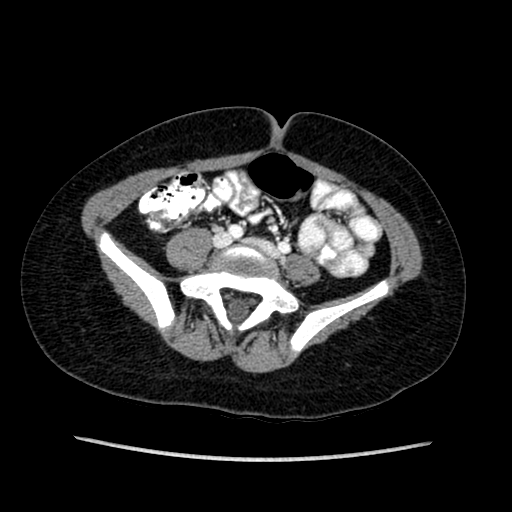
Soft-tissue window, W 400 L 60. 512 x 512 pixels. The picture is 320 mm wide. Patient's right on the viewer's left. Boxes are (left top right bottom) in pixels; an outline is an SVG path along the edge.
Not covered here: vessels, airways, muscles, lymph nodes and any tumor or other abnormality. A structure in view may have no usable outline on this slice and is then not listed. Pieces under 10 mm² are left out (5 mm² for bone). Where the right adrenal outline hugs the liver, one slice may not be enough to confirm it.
Pediatric CT, axial slice, 10-year-old girl, IV and oral contrast given.
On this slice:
Large intestine: outline M187 171H195L201 175V182L206 190L205 196L193 212L172 230L166 233L152 231L147 224L146 218L139 212L138 203L140 197L155 185L167 182L176 174Z; outline M272 150L288 155L315 175L313 185L302 198L290 202H279L256 189L251 183L246 173V165L258 155Z
Small intestine: outline M232 169H240L244 173L249 184L259 194V205L253 211L258 212L269 207L273 212L262 217L254 225H251L246 219L233 211L226 204L219 206L211 212H197L211 191L214 177L222 176L225 171Z; outline M320 179L353 192L365 208V213L382 228L380 237L373 243L374 254L368 259L365 271L358 276H335L305 255L298 245V229L302 220L313 212L310 194Z
Bones: outline M104 233L109 236L116 247L124 255L162 283L174 314L169 325L165 327H160L158 325L156 313L142 289L102 251L99 244L101 236Z; outline M215 272H227L244 278L266 277L273 279L293 296L297 302V307L286 312L275 309L265 319L250 327L240 329L239 327L255 310L263 297L252 291L221 287L219 294L226 318L231 325V328L227 329L220 322L210 304L203 298L187 295L181 286L186 278Z; outline M236 247L251 248L259 253L263 259L241 254L234 256L230 254L226 255L225 253L229 249Z; outline M383 281L387 285V291L383 295L354 307L332 320L312 336L299 350L292 348L290 342L293 335L310 313L349 302L365 294Z
Skin surface: outline M226 106L254 107L279 119L305 112L339 118L386 142L422 176L449 220L465 272V307L459 336L447 359L431 375L370 409L317 421H288L244 417L198 407L155 405L117 397L72 378L43 352L26 319L20 272L28 238L47 204L77 172L132 136L176 116Z